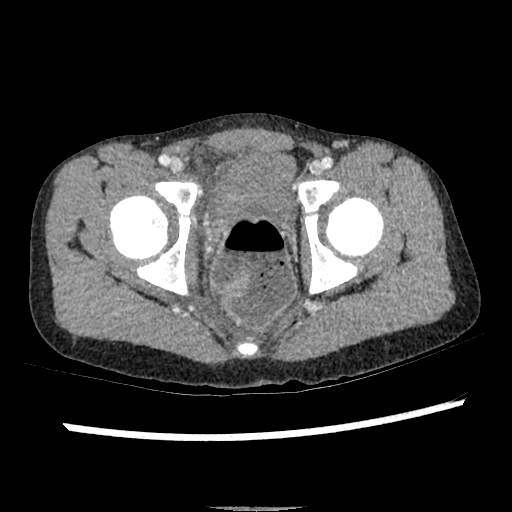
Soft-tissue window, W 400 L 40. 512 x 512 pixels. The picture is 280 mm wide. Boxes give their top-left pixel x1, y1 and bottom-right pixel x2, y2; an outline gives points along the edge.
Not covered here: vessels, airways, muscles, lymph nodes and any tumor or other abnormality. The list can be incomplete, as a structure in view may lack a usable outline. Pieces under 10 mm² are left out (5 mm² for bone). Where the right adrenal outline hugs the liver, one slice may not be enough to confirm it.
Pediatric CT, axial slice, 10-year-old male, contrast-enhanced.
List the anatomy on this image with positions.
| Organ or tissue | Where |
|---|---|
| Right femoral head | outline [137, 195, 150, 197, 161, 208, 168, 221, 166, 245, 157, 254, 143, 259, 133, 259, 118, 252, 110, 228, 112, 208, 119, 201] |
| Rectum | outline [254, 216, 269, 219, 280, 228, 295, 281, 295, 292, 289, 306, 259, 332, 242, 327, 229, 316, 208, 276, 212, 258, 225, 235, 239, 221] |
| Left femoral head | outline [352, 197, 361, 197, 370, 201, 383, 218, 381, 238, 376, 246, 363, 256, 348, 256, 339, 252, 332, 246, 325, 234, 329, 212] |
| Other bones | outline [164, 181, 191, 182, 200, 191, 196, 195, 187, 216, 190, 219, 190, 226, 184, 256, 187, 290, 184, 294, 155, 285, 140, 277, 137, 273, 140, 266, 156, 261, 168, 251, 179, 236, 180, 213, 176, 206, 155, 188, 157, 183]; x1=238 y1=343 x2=256 y2=354; outline [316, 180, 332, 180, 337, 182, 339, 187, 329, 199, 320, 204, 315, 211, 307, 212, 299, 198, 298, 186, 303, 182]; outline [314, 214, 317, 215, 316, 227, 320, 243, 329, 249, 337, 258, 355, 266, 356, 274, 348, 280, 329, 289, 311, 293, 309, 290, 312, 275, 311, 252, 305, 227, 305, 218, 306, 216] |
| Skin surface | outline [242, 113, 271, 114, 332, 132, 379, 138, 408, 150, 427, 163, 445, 187, 475, 271, 479, 310, 470, 328, 441, 347, 361, 375, 316, 384, 290, 383, 248, 389, 190, 387, 127, 377, 80, 363, 54, 350, 34, 323, 28, 291, 32, 215, 38, 193, 48, 175, 68, 157, 109, 138, 161, 132, 209, 118] |